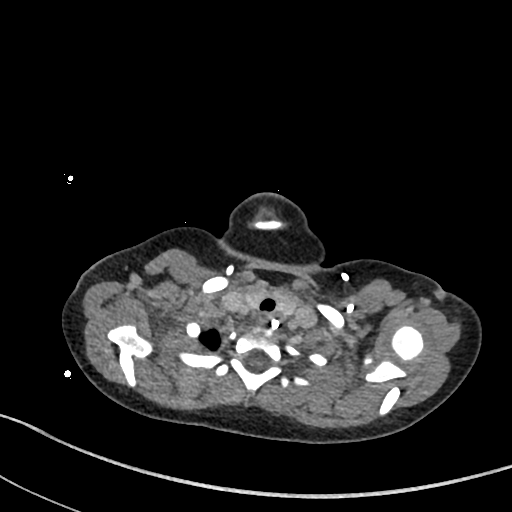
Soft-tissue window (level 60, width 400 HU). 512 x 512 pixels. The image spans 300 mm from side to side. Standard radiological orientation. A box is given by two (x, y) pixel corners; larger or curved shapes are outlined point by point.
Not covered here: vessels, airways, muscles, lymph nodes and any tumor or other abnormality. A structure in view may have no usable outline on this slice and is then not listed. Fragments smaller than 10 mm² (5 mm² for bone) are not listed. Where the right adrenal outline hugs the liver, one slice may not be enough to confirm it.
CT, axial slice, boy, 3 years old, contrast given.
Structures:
Right lung: (200, 330)-(219, 349). Vertebral canal at (243, 348)-(269, 373). Esophagus: (254, 312)-(286, 333); area 1.8 cm². The bone is at outline (121, 326) (132, 326) (135, 329) (136, 333) (147, 342) (151, 348) (150, 351) (143, 357) (135, 355) (132, 357) (133, 374) (135, 379) (135, 382) (132, 385) (128, 382) (120, 365) (120, 348) (108, 336) (111, 330); (181, 354)-(219, 367); (186, 323)-(199, 336); (203, 276)-(227, 292); (216, 365)-(227, 375); (230, 332)-(234, 337); outline (235, 359) (238, 360) (243, 367) (252, 374) (261, 374) (270, 368) (277, 368) (279, 371) (276, 375) (268, 379) (258, 387) (250, 389) (246, 386) (239, 374) (232, 366) (232, 361); outline (241, 338) (246, 338) (257, 342) (265, 341) (268, 344) (276, 346) (279, 350) (279, 358) (276, 360) (273, 359) (260, 347) (253, 347) (247, 351) (239, 353) (236, 349) (236, 345); (258, 222)-(278, 227); (282, 379)-(287, 385); (288, 347)-(296, 354); (296, 378)-(305, 384); (311, 354)-(325, 365); outline (321, 305) (329, 306) (335, 309) (341, 315) (343, 323) (340, 327) (335, 326) (320, 311) (319, 306); (365, 359)-(371, 363); (366, 362)-(404, 381); (380, 388)-(399, 413); (392, 326)-(422, 359). Body surface (skin) at outline (259, 193) (278, 194) (293, 202) (304, 214) (331, 261) (373, 259) (387, 262) (428, 277) (470, 305) (481, 325) (479, 352) (462, 382) (435, 409) (400, 431) (374, 439) (330, 444) (295, 443) (146, 417) (110, 399) (79, 370) (64, 336) (62, 313) (69, 295) (87, 269) (114, 252) (172, 228) (193, 227) (217, 232) (226, 225) (241, 202).